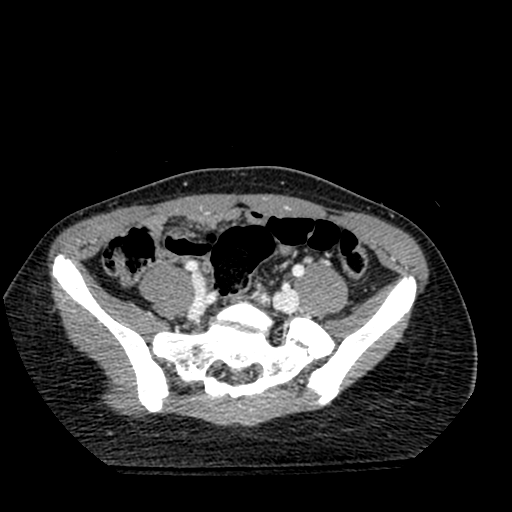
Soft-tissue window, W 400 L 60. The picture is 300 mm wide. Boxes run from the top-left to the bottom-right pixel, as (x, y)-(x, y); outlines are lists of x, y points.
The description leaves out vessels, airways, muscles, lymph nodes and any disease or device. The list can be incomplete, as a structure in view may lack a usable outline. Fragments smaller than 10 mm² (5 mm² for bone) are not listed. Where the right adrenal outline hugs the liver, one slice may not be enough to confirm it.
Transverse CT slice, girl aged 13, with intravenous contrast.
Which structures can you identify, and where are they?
[{"structure": "small bowel", "location": ["outline (233, 207) (259, 207) (330, 220) (339, 227) (337, 244) (320, 253) (314, 253) (302, 244) (287, 255) (279, 255) (278, 243) (271, 231) (260, 222) (247, 222) (242, 212) (233, 220) (221, 220) (217, 223) (216, 237) (208, 255) (209, 273) (204, 273) (201, 257) (188, 256) (178, 264) (161, 261) (158, 243) (151, 228) (140, 222) (159, 212) (210, 216) with a hole (171, 215) (184, 215) (204, 224) (208, 227) (208, 232) (201, 240) (192, 240) (182, 230) (166, 231) (161, 246) (161, 230)"]},
{"structure": "large bowel", "location": ["outline (138, 225) (144, 225) (150, 229) (157, 245) (159, 257) (144, 272) (134, 287) (127, 288) (116, 283) (106, 273) (102, 266) (101, 254) (104, 245) (109, 239) (123, 230)", "outline (253, 223) (264, 226) (270, 232) (276, 243) (276, 253) (257, 267) (251, 277) (251, 287) (247, 292) (222, 297) (212, 288) (213, 275) (209, 266) (212, 246) (218, 234) (230, 224) (243, 226)", "(338, 228)-(367, 279)"]},
{"structure": "bone", "location": ["outline (59, 255) (70, 260) (75, 266) (99, 306) (115, 321) (137, 333) (145, 342) (151, 358) (160, 367) (166, 381) (168, 393) (162, 399) (159, 410) (150, 411) (139, 400) (135, 372) (117, 338) (92, 313) (74, 300) (53, 275) (54, 260)", "outline (244, 302) (271, 320) (264, 336) (272, 347) (285, 343) (285, 334) (294, 318) (308, 316) (332, 340) (331, 352) (314, 358) (287, 381) (270, 386) (259, 394) (232, 397) (226, 393) (213, 398) (208, 396) (202, 380) (183, 379) (173, 361) (154, 353) (153, 340) (158, 333) (205, 333) (216, 322) (217, 316) (230, 306) with a hole (216, 359) (238, 369) (258, 362) (263, 373) (253, 383) (230, 386) (205, 376) (205, 370)", "outline (410, 276) (415, 281) (416, 289) (409, 309) (354, 362) (341, 381) (336, 395) (324, 404) (317, 402) (320, 396) (308, 387) (312, 373) (329, 360) (347, 336) (358, 330) (373, 316) (404, 277)"]},
{"structure": "body surface (skin)", "location": ["outline (262, 165) (302, 170) (380, 202) (415, 223) (433, 241) (455, 279) (473, 325) (477, 343) (475, 386) (445, 428) (415, 456) (392, 469) (301, 475) (122, 473) (85, 447) (40, 394) (10, 328) (4, 303) (6, 289) (46, 231) (76, 210) (189, 170)"]}]